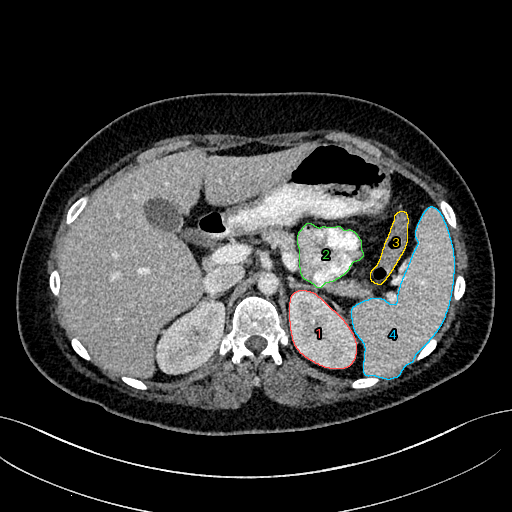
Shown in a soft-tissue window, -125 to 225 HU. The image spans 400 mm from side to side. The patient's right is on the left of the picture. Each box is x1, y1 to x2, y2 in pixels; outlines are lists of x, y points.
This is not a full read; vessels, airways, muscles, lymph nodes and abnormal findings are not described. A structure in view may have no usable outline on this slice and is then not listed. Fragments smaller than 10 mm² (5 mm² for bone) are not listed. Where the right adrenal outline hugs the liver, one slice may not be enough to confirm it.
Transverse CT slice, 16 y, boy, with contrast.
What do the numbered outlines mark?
1: left kidney
2: small bowel
3: large bowel
4: spleen
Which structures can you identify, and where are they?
Vertebral canal: x1=247 y1=336 x2=264 y2=351. The liver is at outline [308, 142, 315, 143, 295, 161, 282, 179, 265, 191, 230, 205, 208, 203, 204, 191, 200, 190, 197, 201, 185, 215, 169, 196, 158, 192, 147, 194, 140, 204, 143, 221, 185, 245, 199, 271, 201, 295, 193, 305, 173, 316, 157, 331, 153, 343, 154, 370, 149, 376, 138, 377, 114, 371, 88, 351, 66, 312, 61, 272, 70, 231, 95, 199, 135, 170, 178, 152, 200, 149, 206, 156, 249, 157, 288, 150]. Gallbladder at outline [153, 194, 168, 198, 178, 207, 183, 216, 183, 230, 190, 228, 199, 231, 219, 240, 222, 245, 215, 250, 211, 250, 201, 245, 186, 241, 177, 235, 164, 233, 151, 226, 144, 218, 142, 205, 144, 199]. Spleen at outline [430, 206, 442, 215, 453, 248, 453, 284, 445, 317, 434, 335, 397, 377, 386, 379, 365, 375, 365, 348, 354, 331, 351, 309, 370, 298, 396, 303, 400, 283, 418, 243, 415, 237, 417, 224]. Stomach at outline [322, 143, 341, 144, 388, 168, 390, 196, 380, 214, 372, 218, 360, 214, 331, 219, 303, 217, 290, 228, 270, 226, 249, 235, 230, 232, 224, 218, 227, 209, 273, 188, 306, 152]. Pancreas: x1=260 y1=229 x2=295 y2=251; x1=325 y1=278 x2=372 y2=298. The duodenum is at x1=197 y1=210 x2=227 y2=238. The small bowel is at outline [306, 223, 311, 223, 319, 228, 322, 226, 340, 226, 344, 230, 354, 231, 361, 240, 363, 256, 354, 261, 340, 277, 326, 282, 321, 287, 316, 287, 302, 277, 299, 267, 297, 235]. Large bowel at outline [399, 211, 404, 211, 407, 214, 407, 242, 402, 254, 389, 275, 381, 284, 377, 284, 371, 281, 370, 272, 380, 258, 384, 243, 394, 220, 394, 215]. The left adrenal is at x1=289 y1=282 x2=317 y2=290. Right kidney: outline [206, 299, 217, 300, 224, 305, 223, 331, 216, 349, 194, 369, 178, 374, 165, 373, 156, 360, 158, 342, 175, 321, 188, 314, 200, 301]. Left kidney at outline [298, 290, 315, 293, 347, 324, 356, 342, 355, 358, 349, 366, 324, 367, 305, 357, 296, 348, 290, 330, 289, 302, 291, 295]. Bone: x1=50 y1=271 x2=60 y2=294; outline [86, 197, 87, 200, 81, 211, 72, 221, 68, 223, 68, 211, 70, 208, 76, 202]; outline [73, 339, 76, 339, 83, 346, 89, 356, 88, 359, 76, 352, 72, 346]; outline [124, 377, 140, 381, 145, 386, 145, 388, 140, 389, 128, 384, 122, 379]; outline [252, 297, 261, 298, 269, 302, 277, 313, 279, 326, 287, 338, 286, 343, 283, 343, 280, 337, 277, 340, 277, 350, 281, 358, 280, 363, 277, 363, 270, 354, 264, 355, 262, 353, 268, 341, 260, 332, 249, 333, 243, 343, 251, 352, 251, 355, 243, 355, 239, 361, 234, 362, 232, 360, 234, 352, 231, 347, 224, 353, 220, 352, 222, 341, 233, 329, 234, 313, 237, 306, 246, 298]; x1=353 y1=378 x2=377 y2=387; outline [431, 340, 435, 340, 435, 347, 427, 355, 418, 359, 420, 352]; outline [442, 202, 445, 202, 451, 208, 455, 217, 455, 226, 451, 225, 446, 219, 441, 208]; x1=454 y1=277 x2=465 y2=299. Body surface (skin): outline [219, 92, 257, 95, 322, 92, 359, 98, 408, 120, 447, 157, 479, 209, 491, 247, 495, 276, 491, 328, 483, 348, 466, 369, 400, 405, 358, 419, 304, 431, 240, 435, 188, 435, 129, 421, 95, 403, 69, 395, 38, 370, 20, 338, 16, 288, 26, 243, 56, 175, 87, 140, 123, 114, 167, 98].